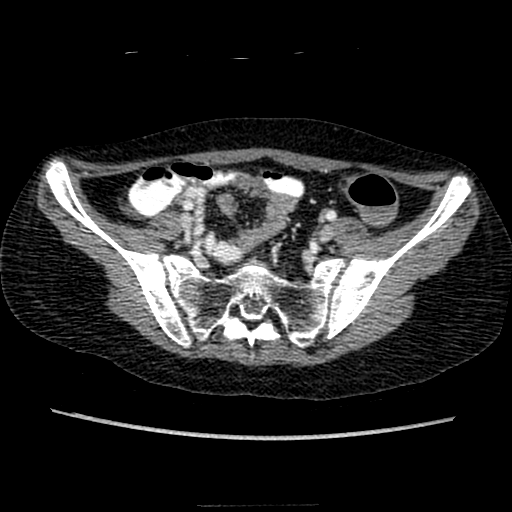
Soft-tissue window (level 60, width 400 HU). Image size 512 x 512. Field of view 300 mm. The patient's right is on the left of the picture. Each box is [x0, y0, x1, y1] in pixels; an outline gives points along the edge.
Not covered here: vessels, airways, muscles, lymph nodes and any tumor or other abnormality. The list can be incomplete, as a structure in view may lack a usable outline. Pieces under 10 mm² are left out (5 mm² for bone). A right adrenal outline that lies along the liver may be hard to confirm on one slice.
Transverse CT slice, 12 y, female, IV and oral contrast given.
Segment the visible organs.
Small intestine: outline 174,161 271,168 300,179 305,189 285,226 276,235 240,262 223,264 193,244 195,204 190,197 177,199 161,213 141,219 129,216 122,206 122,193 136,174 148,166. Large intestine: outline 363,172 381,174 394,187 397,193 398,206 396,215 390,223 381,226 370,226 366,224 356,207 340,189 339,182 344,177. The bones are at outline 56,162 64,165 75,196 86,214 120,247 144,254 154,253 161,263 164,262 165,256 181,256 206,278 184,278 189,274 180,272 181,281 176,297 168,279 169,272 163,267 166,278 164,285 189,338 188,345 177,342 164,331 141,292 134,271 122,255 58,201 46,177 47,171; outline 178,300 182,300 186,306 192,309 192,325 189,320 188,312; [194, 328, 210, 338]; outline 226,311 227,316 230,319 237,319 245,326 245,328 249,332 256,329 261,324 265,323 270,324 273,330 279,336 274,339 255,338 252,344 249,343 246,337 230,339 224,334 224,326 221,323 218,323 218,321; outline 247,265 261,266 269,273 264,273 260,276 261,279 256,280 257,282 260,282 260,285 263,288 260,293 254,291 250,294 244,291 243,284 251,281 254,278 251,274 245,271 238,275 240,277 237,276 231,279 229,278 229,276 237,274 243,267; [231, 294, 243, 302]; [240, 306, 261, 319]; [272, 276, 286, 282]; [276, 308, 287, 323]; outline 326,300 327,313 325,315 325,321 323,325 318,329 313,337 298,337 296,339 300,344 303,345 301,346 293,342 290,339 291,334 295,332 301,334 306,332 308,333 320,324 320,319 317,317 317,310 319,308 318,306 323,304; outline 332,259 341,260 343,262 343,266 339,269 339,271 331,282 331,287 326,297 320,290 323,288 321,286 318,286 316,288 313,288 311,286 316,267 321,262; outline 457,176 465,178 469,187 469,192 463,201 439,227 404,252 392,264 359,314 335,335 328,337 332,296 350,262 355,258 378,261 391,257 430,220 450,182. Skin surface: outline 242,116 312,118 341,124 405,146 447,156 468,167 480,180 510,229 510,300 491,344 472,359 432,379 371,395 333,401 224,397 149,383 105,359 57,345 37,335 16,318 1,297 1,226 30,175 44,158 69,146 104,145 194,122.